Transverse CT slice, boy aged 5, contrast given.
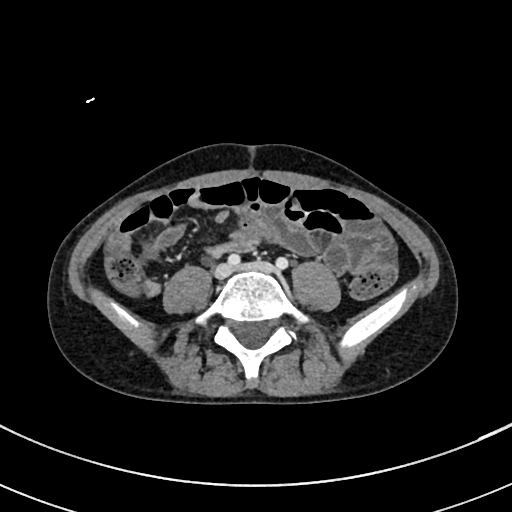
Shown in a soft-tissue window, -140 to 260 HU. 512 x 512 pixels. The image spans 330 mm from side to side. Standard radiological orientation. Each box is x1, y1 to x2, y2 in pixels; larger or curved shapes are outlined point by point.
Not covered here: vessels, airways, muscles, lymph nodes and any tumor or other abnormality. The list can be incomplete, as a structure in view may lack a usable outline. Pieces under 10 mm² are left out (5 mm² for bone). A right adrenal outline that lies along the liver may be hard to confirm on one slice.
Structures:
Small bowel: outline [246, 176, 275, 180, 294, 188, 335, 188, 363, 201, 394, 238, 398, 260, 370, 265, 356, 274, 347, 271, 337, 276, 318, 254, 303, 256, 261, 238, 230, 239, 228, 236, 239, 227, 240, 218, 231, 207, 226, 218, 218, 222, 215, 217, 224, 207, 203, 209, 189, 204, 178, 207, 169, 219, 169, 226, 183, 222, 187, 222, 187, 226, 174, 243, 160, 251, 161, 262, 153, 260, 144, 265, 138, 258, 140, 240, 152, 241, 163, 230, 164, 226, 158, 220, 130, 235, 131, 250, 113, 245, 104, 253, 105, 241, 114, 227, 158, 194, 171, 188, 201, 187]; x1=146 y1=279 x2=161 y2=298
Large bowel: x1=104 y1=247 x2=146 y2=296; outline [248, 240, 260, 241, 256, 245, 256, 247, 250, 251, 229, 251, 220, 257, 214, 257, 203, 249, 204, 247, 214, 246, 224, 242, 238, 242]; x1=348 y1=263 x2=398 y2=300
Bone: outline [113, 303, 134, 319, 137, 322, 137, 325, 136, 326, 131, 323, 123, 316, 120, 316, 113, 307]; outline [250, 272, 258, 272, 272, 277, 289, 302, 306, 317, 306, 321, 299, 325, 296, 317, 286, 311, 277, 317, 253, 320, 235, 320, 216, 311, 203, 321, 196, 320, 214, 303, 232, 278]; outline [221, 326, 226, 327, 242, 346, 250, 350, 259, 349, 281, 327, 291, 338, 291, 341, 278, 350, 266, 355, 259, 363, 257, 375, 255, 377, 248, 378, 246, 377, 244, 366, 239, 358, 234, 353, 215, 341, 215, 335]; outline [403, 290, 405, 290, 405, 298, 397, 312, 391, 318, 359, 342, 350, 346, 342, 345, 342, 341, 345, 334, 353, 325, 375, 311]
Body surface (skin): outline [219, 143, 286, 144, 311, 150, 357, 173, 409, 207, 431, 226, 445, 245, 453, 264, 457, 312, 447, 343, 424, 369, 391, 388, 349, 399, 294, 404, 202, 404, 158, 401, 119, 393, 86, 377, 64, 356, 50, 328, 47, 292, 52, 262, 65, 237, 96, 207, 152, 169, 190, 150]